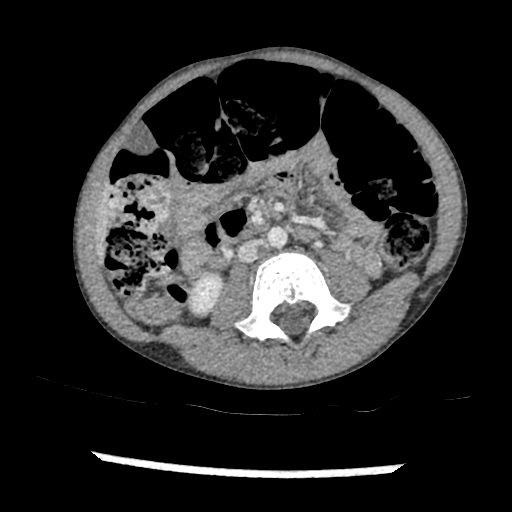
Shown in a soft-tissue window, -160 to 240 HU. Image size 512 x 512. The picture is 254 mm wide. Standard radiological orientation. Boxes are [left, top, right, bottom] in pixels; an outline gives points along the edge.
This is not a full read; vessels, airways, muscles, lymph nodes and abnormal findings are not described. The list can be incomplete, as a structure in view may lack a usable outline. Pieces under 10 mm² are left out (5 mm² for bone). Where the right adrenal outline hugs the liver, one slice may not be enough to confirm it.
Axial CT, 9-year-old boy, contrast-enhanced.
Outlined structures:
[{"structure": "liver", "location": ["outline 104,190 106,192 105,231 101,251 98,253 95,249 95,221 98,203"]},
{"structure": "large intestine", "location": ["outline 247,57 308,64 356,80 404,124 427,158 439,191 437,213 429,219 432,232 429,252 417,264 398,272 386,266 378,250 383,225 367,218 350,203 319,130 302,147 253,163 240,178 226,184 197,184 183,178 174,168 170,171 172,207 167,221 179,250 179,265 175,271 188,289 185,311 166,324 140,323 121,308 100,262 108,223 109,162 120,146 138,156 146,156 157,147 152,132 142,120 143,113 154,102 191,78"]},
{"structure": "gallbladder", "location": ["outline 138,122 141,122 147,128 155,145 155,147 147,153 137,153 132,151 127,147 125,143 125,138 129,130"]},
{"structure": "small intestine", "location": ["outline 319,134 349,204 367,220 381,225 376,250 384,266 382,276 372,280 363,269 323,240 303,244 282,226 272,225 241,241 233,249 221,245 220,251 230,267 222,273 204,269 190,287 178,272 182,256 169,222 174,208 172,171 196,186 225,186 244,177 254,164 291,154"]},
{"structure": "right kidney", "location": ["outline 206,271 216,272 220,274 223,278 223,288 210,312 205,317 198,318 193,316 188,311 187,303 195,284 201,275"]},
{"structure": "bones", "location": ["outline 284,253 301,254 310,259 323,277 329,294 349,309 345,317 332,326 325,325 311,332 309,328 316,316 314,304 307,299 298,299 293,303 284,299 269,313 269,320 283,332 286,339 267,337 261,340 247,335 236,324 252,312 258,268 267,260"]},
{"structure": "skin surface", "location": ["outline 273,45 299,46 300,50 332,58 390,88 413,104 437,129 455,158 465,189 467,216 461,249 445,283 419,319 381,354 345,375 322,383 288,389 250,389 176,371 137,353 110,334 88,307 78,284 73,260 73,222 82,183 95,158 119,124 160,83 209,57"]}]